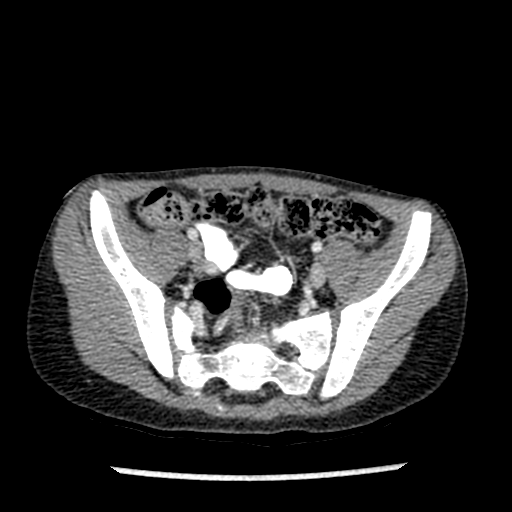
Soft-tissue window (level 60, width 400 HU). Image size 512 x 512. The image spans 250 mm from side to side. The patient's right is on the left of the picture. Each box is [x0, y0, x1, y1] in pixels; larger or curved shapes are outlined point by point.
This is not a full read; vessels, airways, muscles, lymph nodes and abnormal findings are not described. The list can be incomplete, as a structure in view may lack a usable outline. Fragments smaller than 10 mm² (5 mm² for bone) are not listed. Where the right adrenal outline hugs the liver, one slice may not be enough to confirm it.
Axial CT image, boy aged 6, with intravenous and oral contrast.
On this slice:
Large intestine: outline 157,183 198,191 257,187 300,195 350,197 379,213 383,232 378,242 364,244 293,238 266,230 245,232 209,220 175,228 156,227 141,218 136,203 148,188; outline 195,272 219,274 231,288 237,301 238,311 234,322 228,328 210,331 198,325 179,298 179,284 189,274
Small intestine: outline 199,224 215,224 221,227 235,246 240,262 251,271 280,265 286,267 291,276 291,284 286,293 245,290 235,287 219,266 215,262 208,260 202,237 196,227
Skeleton: outline 96,190 106,198 118,240 131,264 159,288 165,300 163,313 172,356 171,377 160,373 150,361 133,320 130,305 96,248 90,220 90,201; outline 176,306 194,325 190,336 193,353 215,355 233,342 259,342 277,358 296,363 301,354 299,348 285,339 279,342 274,332 290,322 327,310 331,326 329,353 317,369 303,368 314,375 305,393 286,393 271,380 254,390 238,390 216,375 194,388 186,385 178,374 185,352 176,348 172,333 171,318; outline 415,211 430,214 429,240 424,258 413,276 381,311 367,339 370,345 364,346 350,380 336,394 324,396 322,388 335,347 341,314 350,304 369,297 384,284 400,258
Outer skin contour: outline 231,165 283,167 326,174 422,196 440,207 453,227 463,254 468,310 457,358 444,381 430,395 393,415 348,430 232,435 163,431 121,421 68,401 44,382 28,353 27,304 42,238 68,191 85,178 100,173